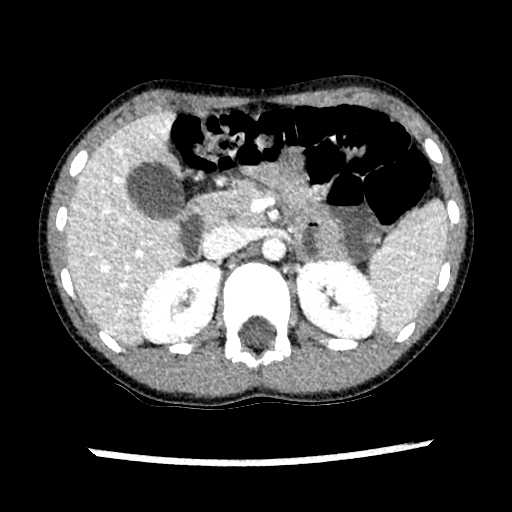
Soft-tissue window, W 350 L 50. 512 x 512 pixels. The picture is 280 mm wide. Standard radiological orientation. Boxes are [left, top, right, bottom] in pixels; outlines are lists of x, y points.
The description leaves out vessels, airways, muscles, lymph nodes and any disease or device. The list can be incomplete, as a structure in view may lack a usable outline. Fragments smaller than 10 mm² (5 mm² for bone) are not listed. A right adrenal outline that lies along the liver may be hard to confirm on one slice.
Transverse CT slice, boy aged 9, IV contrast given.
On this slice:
[{"structure": "spinal canal", "location": ["[239, 315, 275, 349]"]},
{"structure": "liver", "location": ["outline 160,109 173,110 165,148 175,159 177,169 159,159 141,159 126,171 123,191 142,216 156,222 170,222 174,226 180,260 161,271 145,288 138,307 141,342 129,345 113,338 96,323 72,283 65,255 68,211 76,182 96,150 128,122"]},
{"structure": "gallbladder", "location": ["outline 144,160 161,162 176,174 183,194 183,208 174,219 165,221 152,219 139,210 128,198 124,188 126,174 132,166"]},
{"structure": "spleen", "location": ["outline 433,198 442,203 448,223 439,274 415,318 381,341 376,336 378,308 369,276 370,258 391,230"]},
{"structure": "pancreas", "location": ["[201, 186, 265, 225]"]},
{"structure": "duodenum", "location": ["[176, 196, 212, 261]"]},
{"structure": "small intestine", "location": ["outline 382,111 407,129 411,142 392,162 371,168 361,178 363,201 383,231 381,241 363,263 348,259 297,259 289,248 281,224 283,215 273,196 238,170 264,164 291,147 310,148 329,136 356,134"]},
{"structure": "large intestine", "location": ["outline 338,103 356,103 372,107 377,112 365,127 355,133 333,133 307,147 291,145 257,165 240,165 220,173 203,173 188,167 169,138 172,122 179,114", "outline 411,146 418,148 429,159 433,171 432,182 421,200 390,229 386,230 366,201 364,176 378,167 394,163"]},
{"structure": "right kidney", "location": ["outline 206,260 215,262 221,271 221,282 208,323 191,337 177,343 157,343 147,339 141,324 140,307 150,284 169,268 183,268"]},
{"structure": "left kidney", "location": ["outline 326,261 347,262 367,280 376,308 375,326 369,335 363,338 341,337 322,329 304,314 296,286 298,272 304,264"]},
{"structure": "bones", "location": ["[56, 207, 67, 230]", "[61, 268, 73, 296]", "[70, 151, 87, 176]", "[99, 331, 120, 352]", "[170, 342, 191, 354]", "outline 248,263 260,263 273,268 286,283 289,293 290,310 286,326 289,355 266,364 262,361 255,366 249,366 242,361 233,362 225,355 227,327 223,315 223,290 232,272 with a hole 253,314 264,316 277,330 275,349 267,351 259,360 255,360 247,352 240,351 237,336 241,323", "[328, 338, 356, 350]", "[397, 322, 414, 341]", "[425, 139, 442, 162]", "[437, 263, 450, 290]", "[447, 200, 459, 223]"]},
{"structure": "skin surface", "location": ["outline 335,75 375,78 402,91 441,130 459,160 471,200 473,246 461,292 440,330 392,378 362,395 338,403 303,405 257,398 200,409 161,403 123,387 96,364 68,333 52,303 42,272 38,245 40,211 48,182 67,147 110,101 144,82 176,79 237,87 271,87"]}]